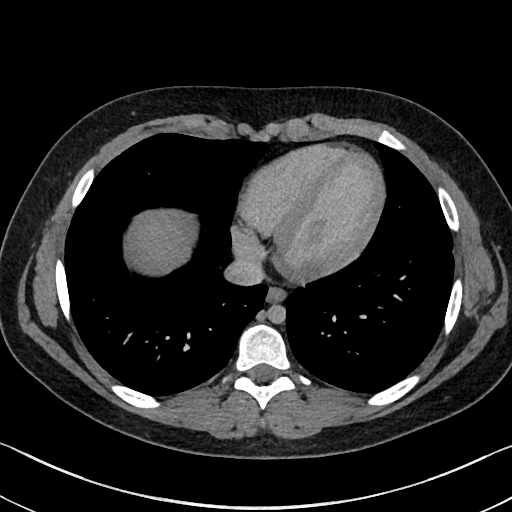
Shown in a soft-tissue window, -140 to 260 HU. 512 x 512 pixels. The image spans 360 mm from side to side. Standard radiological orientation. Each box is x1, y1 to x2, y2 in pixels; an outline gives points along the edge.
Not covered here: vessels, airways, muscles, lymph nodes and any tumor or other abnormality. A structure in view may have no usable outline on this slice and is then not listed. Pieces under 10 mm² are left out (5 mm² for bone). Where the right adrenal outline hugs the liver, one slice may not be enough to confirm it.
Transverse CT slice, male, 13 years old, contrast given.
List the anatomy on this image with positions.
| Organ or tissue | Where |
|---|---|
| Right lung | outline [157, 134, 182, 134, 204, 140, 246, 140, 263, 142, 267, 146, 241, 177, 228, 227, 230, 245, 217, 266, 223, 279, 234, 286, 265, 285, 267, 291, 263, 306, 241, 330, 233, 352, 218, 371, 192, 387, 165, 395, 133, 389, 95, 359, 74, 321, 65, 260, 66, 237, 72, 219, 95, 178, 117, 156] with a hole [158, 205, 176, 205, 198, 212, 204, 225, 200, 245, 186, 266, 165, 278, 147, 280, 131, 277, 121, 260, 121, 229, 134, 213] with a hole [130, 331, 132, 336, 123, 345, 121, 343] with a hole [185, 341, 190, 348, 183, 352, 181, 348]; 165.0 cm² |
| Liver | outline [162, 208, 195, 214, 199, 224, 197, 239, 190, 256, 183, 263, 162, 276, 146, 275, 133, 270, 127, 264, 124, 237, 136, 215, 147, 210]; 20.3 cm² |
| Heart | outline [332, 142, 354, 144, 368, 152, 377, 162, 385, 184, 381, 211, 358, 255, 335, 271, 298, 285, 274, 279, 258, 264, 238, 259, 232, 246, 231, 227, 240, 192, 249, 177, 262, 166, 296, 149]; 81.7 cm² |
| Spinal canal | x1=254 y1=364 x2=275 y2=381 |
| Esophagus | x1=266 y1=286 x2=286 y2=303; 1.4 cm² |
| Left lung | outline [379, 145, 406, 158, 435, 193, 451, 235, 453, 275, 441, 328, 426, 355, 406, 375, 382, 389, 353, 391, 325, 381, 296, 358, 288, 340, 286, 301, 297, 288, 305, 289, 308, 284, 343, 270, 368, 247, 388, 197, 388, 172] with a hole [393, 293, 396, 293, 403, 301, 399, 302, 393, 298, 391, 296] with a hole [359, 313, 366, 313, 368, 318, 361, 320, 357, 316]; 112.9 cm² |
| Bones | outline [58, 261, 61, 263, 63, 267, 67, 287, 67, 296, 69, 303, 67, 317, 60, 304, 56, 287, 55, 270]; outline [90, 170, 93, 174, 91, 182, 81, 200, 76, 205, 74, 205, 72, 203, 72, 198, 75, 189, 82, 177]; outline [114, 386, 122, 386, 149, 396, 158, 405, 155, 407, 135, 406, 120, 397, 113, 390]; outline [281, 377, 286, 377, 289, 379, 294, 385, 293, 388, 284, 389, 274, 394, 266, 402, 263, 408, 260, 406, 259, 402, 254, 396, 247, 391, 243, 389, 238, 389, 234, 386, 235, 382, 239, 378, 247, 378, 254, 385, 260, 387, 269, 386, 278, 378]; x1=236 y1=325 x2=289 y2=370; x1=300 y1=377 x2=309 y2=383; outline [414, 376, 417, 378, 417, 381, 410, 389, 397, 399, 379, 405, 371, 404, 369, 402, 375, 395]; outline [384, 131, 386, 131, 395, 138, 403, 147, 396, 148, 379, 141, 379, 138]; outline [440, 189, 442, 189, 453, 202, 458, 218, 457, 229, 452, 228, 446, 220, 440, 202]; outline [457, 281, 459, 281, 461, 285, 461, 301, 455, 321, 452, 327, 447, 332, 445, 323, 446, 312, 452, 293, 452, 289] |
| Skin surface | outline [168, 86, 365, 88, 415, 102, 458, 131, 510, 199, 510, 372, 474, 404, 441, 421, 364, 449, 301, 459, 216, 457, 161, 447, 91, 419, 47, 389, 16, 360, 1, 339, 1, 237, 39, 165, 70, 127, 112, 100] |